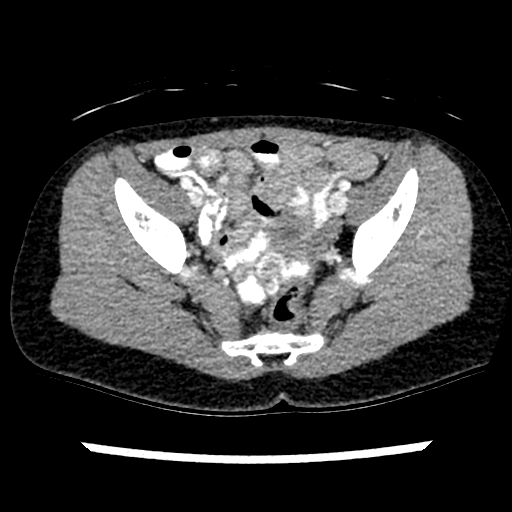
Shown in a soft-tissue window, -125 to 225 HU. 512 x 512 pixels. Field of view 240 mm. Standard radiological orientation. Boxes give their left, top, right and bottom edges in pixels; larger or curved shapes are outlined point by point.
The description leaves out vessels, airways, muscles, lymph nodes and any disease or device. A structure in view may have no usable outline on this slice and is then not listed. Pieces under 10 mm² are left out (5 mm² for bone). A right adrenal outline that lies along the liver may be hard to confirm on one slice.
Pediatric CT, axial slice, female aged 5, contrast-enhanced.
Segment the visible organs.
Small intestine: outline (261, 136) (295, 144) (365, 148) (376, 154) (378, 164) (368, 178) (342, 178) (329, 193) (327, 207) (335, 218) (341, 220) (341, 226) (336, 241) (326, 251) (307, 285) (299, 279) (286, 279) (261, 311) (246, 316) (226, 269) (200, 241) (197, 224) (205, 199) (204, 190) (191, 176) (170, 177) (155, 168) (151, 161) (158, 153) (179, 144) (236, 146) with a hole (288, 218) (297, 219) (302, 224) (304, 236) (299, 244) (280, 244) (271, 236) (272, 224). Large intestine at left=266, top=281, right=304, bottom=329. Urinary bladder at left=273, top=220, right=302, bottom=243. Skeleton at outline (119, 178) (125, 180) (149, 207) (175, 224) (180, 230) (188, 254) (182, 268) (177, 273) (169, 271) (158, 263) (132, 235) (123, 220) (115, 197) (114, 185); outline (266, 333) (292, 334) (301, 337) (318, 334) (322, 337) (323, 343) (315, 351) (298, 354) (295, 361) (290, 365) (287, 365) (284, 362) (290, 356) (290, 351) (276, 353) (257, 352) (255, 355) (261, 362) (261, 365) (256, 366) (247, 355) (229, 355) (222, 348) (223, 342) (242, 341); outline (410, 169) (415, 170) (418, 178) (416, 202) (411, 216) (404, 230) (381, 262) (366, 276) (358, 275) (352, 259) (355, 234) (364, 222) (374, 216) (390, 200). The outer skin contour is at outline (236, 115) (315, 116) (402, 125) (430, 133) (467, 156) (485, 176) (510, 217) (510, 301) (487, 358) (467, 372) (377, 401) (330, 408) (280, 406) (248, 412) (197, 411) (152, 403) (52, 373) (33, 363) (16, 341) (10, 317) (10, 294) (28, 220) (50, 177) (78, 150) (115, 130) (188, 118).